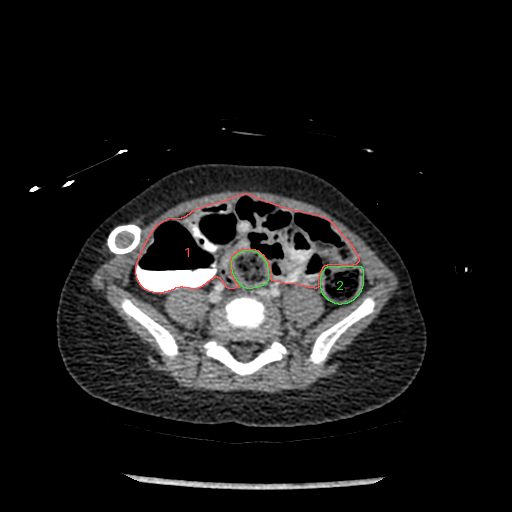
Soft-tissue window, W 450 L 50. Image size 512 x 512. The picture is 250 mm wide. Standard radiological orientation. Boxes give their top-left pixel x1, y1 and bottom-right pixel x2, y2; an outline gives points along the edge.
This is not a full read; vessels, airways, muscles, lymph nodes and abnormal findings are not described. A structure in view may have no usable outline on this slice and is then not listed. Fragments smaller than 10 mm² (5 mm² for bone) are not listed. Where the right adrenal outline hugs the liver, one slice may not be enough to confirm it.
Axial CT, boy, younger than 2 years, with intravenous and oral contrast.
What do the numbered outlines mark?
1: small intestine
2: large intestine
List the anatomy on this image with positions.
- Small intestine: outline [244, 193, 327, 218, 352, 245, 359, 261, 353, 265, 325, 265, 318, 277, 319, 286, 314, 288, 271, 280, 264, 256, 254, 249, 242, 249, 230, 259, 231, 274, 238, 287, 228, 288, 216, 276, 198, 288, 181, 286, 161, 293, 148, 291, 139, 284, 135, 274, 136, 262, 157, 224]
- Large intestine: x1=231 y1=250 x2=268 y2=288; x1=320 y1=266 x2=363 y2=304
- Skeleton: outline [125, 300, 130, 301, 139, 310, 160, 325, 171, 335, 177, 346, 177, 353, 172, 356, 164, 353, 155, 337, 148, 329, 124, 310, 122, 304]; outline [211, 341, 214, 341, 217, 345, 224, 348, 236, 361, 241, 363, 249, 363, 253, 361, 260, 354, 269, 349, 274, 342, 281, 344, 285, 348, 286, 352, 281, 355, 282, 356, 280, 359, 270, 361, 255, 371, 249, 374, 242, 375, 232, 370, 220, 360, 209, 356, 206, 353, 207, 349, 204, 346]; x1=226 y1=297 x2=264 y2=327; outline [367, 298, 370, 298, 374, 303, 372, 311, 349, 325, 334, 341, 326, 356, 320, 362, 315, 363, 312, 361, 311, 354, 318, 337, 323, 332, 347, 317, 357, 309]
- Outer skin contour: outline [209, 163, 276, 165, 314, 174, 341, 191, 386, 237, 407, 269, 426, 334, 419, 370, 402, 393, 383, 406, 355, 417, 311, 426, 262, 428, 193, 424, 129, 411, 92, 396, 73, 379, 60, 354, 56, 321, 64, 282, 82, 246, 104, 219, 155, 181, 182, 168]